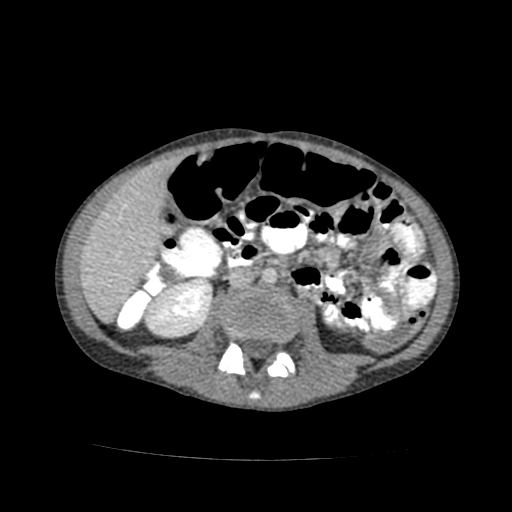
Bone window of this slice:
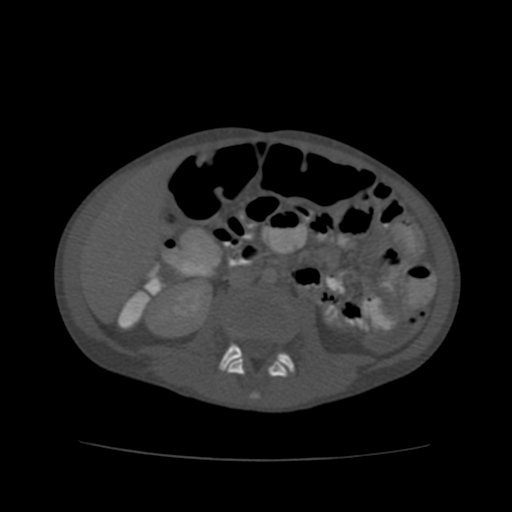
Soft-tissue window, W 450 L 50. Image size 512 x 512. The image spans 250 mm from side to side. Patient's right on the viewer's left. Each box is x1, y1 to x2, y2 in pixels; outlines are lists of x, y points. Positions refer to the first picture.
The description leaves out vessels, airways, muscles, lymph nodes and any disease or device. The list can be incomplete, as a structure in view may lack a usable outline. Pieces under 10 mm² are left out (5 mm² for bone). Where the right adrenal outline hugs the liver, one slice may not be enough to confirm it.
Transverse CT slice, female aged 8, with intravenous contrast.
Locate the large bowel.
Outline [241, 139, 292, 142, 338, 160, 365, 166, 379, 176, 360, 200, 336, 210, 322, 209, 302, 201, 284, 201, 260, 189, 260, 180, 256, 179, 218, 213, 208, 228, 209, 235, 223, 251, 216, 275, 192, 274, 165, 285, 147, 301, 138, 320, 119, 328, 117, 316, 120, 308, 158, 256, 161, 210, 170, 171, 182, 158, 194, 152]; outline [425, 308, 429, 308, 429, 311, 420, 329, 412, 337, 395, 349, 385, 353, 376, 353, 365, 347, 360, 342, 363, 337, 369, 334, 386, 332, 393, 329, 397, 325, 406, 321].
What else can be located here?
- Liver: outline [172, 157, 175, 161, 163, 179, 153, 258, 121, 301, 113, 320, 105, 322, 92, 310, 82, 290, 80, 265, 87, 236, 110, 199, 126, 182, 146, 167]
- Small bowel: outline [381, 179, 396, 189, 418, 220, 425, 235, 429, 260, 437, 275, 431, 301, 408, 318, 383, 330, 349, 331, 327, 322, 320, 308, 288, 282, 283, 265, 276, 260, 249, 267, 226, 268, 226, 250, 211, 230, 251, 198, 267, 194, 285, 203, 334, 212, 361, 201]
- Right kidney: outline [195, 277, 208, 279, 212, 285, 211, 303, 202, 325, 197, 330, 180, 337, 162, 337, 151, 332, 144, 322, 144, 312, 152, 298, 178, 282]
- Bone: x1=218 y1=344 x2=244 y2=374; x1=268 y1=353 x2=294 y2=377
- Body surface (skin): outline [218, 129, 259, 135, 304, 133, 333, 140, 397, 175, 425, 198, 447, 231, 459, 271, 459, 292, 453, 318, 443, 339, 427, 359, 404, 375, 348, 397, 297, 410, 256, 411, 195, 399, 117, 373, 84, 353, 66, 327, 56, 295, 56, 257, 68, 222, 85, 198, 125, 165, 169, 142]